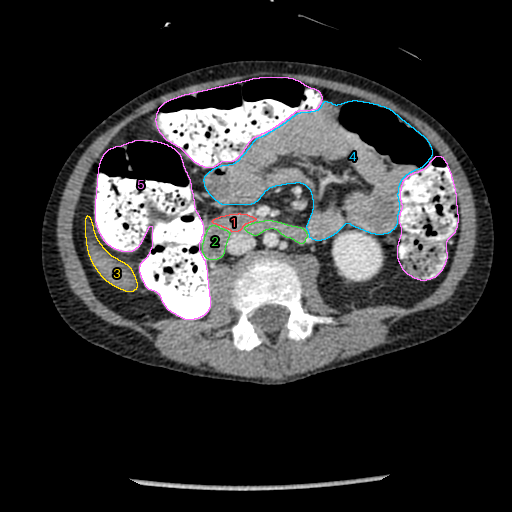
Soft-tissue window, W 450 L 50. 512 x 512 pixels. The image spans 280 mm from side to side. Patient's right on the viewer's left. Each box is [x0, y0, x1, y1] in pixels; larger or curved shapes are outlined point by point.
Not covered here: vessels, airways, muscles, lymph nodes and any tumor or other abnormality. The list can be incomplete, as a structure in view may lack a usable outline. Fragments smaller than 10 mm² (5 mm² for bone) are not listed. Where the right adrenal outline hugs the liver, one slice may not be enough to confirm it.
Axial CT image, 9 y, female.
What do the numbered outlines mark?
1: pancreas
2: duodenum
3: liver
4: small intestine
5: large intestine
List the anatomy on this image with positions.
[{"structure": "liver", "location": ["outline 87,215 91,219 95,235 102,246 112,256 124,262 131,268 137,282 137,287 133,291 125,291 112,285 100,275 93,265 88,254 85,237 85,218"]},
{"structure": "pancreas", "location": ["outline 238,213 247,214 256,219 246,223 238,231 231,231 211,221 220,216"]},
{"structure": "duodenum", "location": ["[202, 225, 230, 259]", "outline 264,220 272,220 292,226 301,227 306,231 307,237 303,243 299,243 289,237 284,236 273,228 266,229 257,235 253,235 244,229 244,227 248,224"]},
{"structure": "small intestine", "location": ["outline 352,100 389,108 423,135 432,149 428,161 401,180 397,194 397,224 390,232 370,233 346,223 325,239 312,239 306,228 313,208 312,195 299,182 270,187 251,204 221,204 206,190 204,176 218,166 237,161 256,138 297,113 317,110 324,101 336,105"]},
{"structure": "large intestine", "location": ["outline 134,140 152,140 174,148 180,154 190,179 194,206 203,224 199,250 206,264 210,296 208,311 198,318 184,319 171,312 160,296 145,286 139,266 152,246 151,226 139,246 132,251 111,247 98,231 95,198 100,160 108,149", "outline 259,77 298,80 318,90 321,102 316,109 296,111 272,129 254,137 235,160 222,161 213,167 194,162 159,132 155,118 164,102 184,94", "outline 435,156 443,157 451,173 458,222 455,232 446,242 447,258 442,270 435,277 420,280 407,274 397,258 401,234 400,190 408,175 423,169"]},
{"structure": "left kidney", "location": ["[332, 231, 383, 281]"]},
{"structure": "bones", "location": ["outline 269,264 285,264 294,272 301,291 299,302 304,313 331,320 315,321 308,335 295,339 288,335 290,331 287,323 290,310 280,303 264,302 246,314 260,343 250,350 240,349 234,344 232,331 242,315 241,310 234,304 234,300 236,301 239,297 236,292 237,281 255,266"]},
{"structure": "skin surface", "location": ["outline 238,61 309,63 357,74 417,105 459,143 485,189 493,225 493,256 481,296 458,325 438,337 385,355 287,383 260,384 201,377 140,363 89,342 65,322 52,300 42,265 44,215 62,166 97,125 145,91 194,70"]}]